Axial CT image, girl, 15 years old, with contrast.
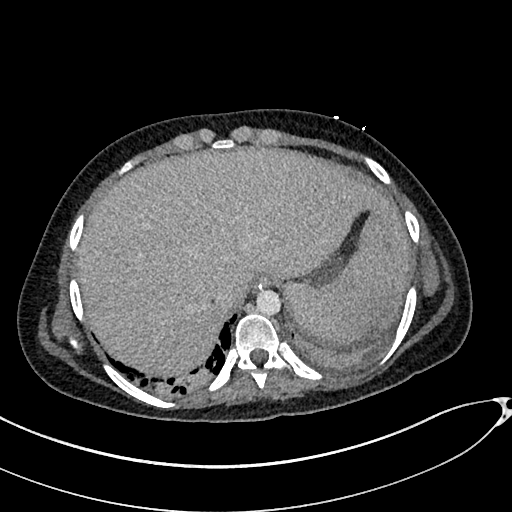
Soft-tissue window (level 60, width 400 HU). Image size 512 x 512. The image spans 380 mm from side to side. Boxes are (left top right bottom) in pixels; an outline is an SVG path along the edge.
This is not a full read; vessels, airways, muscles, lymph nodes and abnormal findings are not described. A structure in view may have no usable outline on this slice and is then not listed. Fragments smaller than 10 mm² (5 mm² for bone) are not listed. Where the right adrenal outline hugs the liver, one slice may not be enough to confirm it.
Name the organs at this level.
Liver, right lung, esophagus, spinal canal, spleen and stomach.
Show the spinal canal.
At (250 348 268 365).
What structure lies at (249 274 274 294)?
Esophagus.
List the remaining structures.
Liver: outline M234 146L276 147L303 152L369 177L389 195L400 214L409 241L410 262L406 264L400 240L386 217L376 209H368L356 218L335 251L314 269L300 276L278 280L268 272L253 275L247 282L244 302L223 324L211 353L201 364L173 377H151L110 354L85 319L82 295L72 267L82 229L98 198L128 172L175 154Z
Right lung: (220 327 229 346)
Spleen: outline M373 211L387 222L401 251L405 283L399 311L390 327L367 346L350 350L325 347L312 340L296 324L284 302L282 283L292 281L314 289L330 283L350 261L362 227Z
Stomach: outline M340 249L346 254L347 259L338 272L328 282L318 287H315L306 283L303 280L305 277L322 266Z
Skeleton: outline M80 216L83 217L81 233L77 244L73 249L70 246L69 237L74 224Z; (69 280 82 319); outline M106 365L117 372L125 380L142 391L164 402H169L173 405L169 407H160L152 405L134 397L122 389L109 376L104 367Z; (121 163 131 172); outline M251 314H257L267 319L275 331L278 342H285L304 364L321 377L310 379L298 375L284 358L279 345L276 353L285 365L280 368H265L264 364L268 360L269 353L263 347L258 346L249 352V359L255 366L254 369H242L239 367L240 356L238 355L229 372L228 379L218 388L211 390L209 387L222 369L228 353L236 347L238 324L243 318Z; (213 140 233 147); (252 373 266 388); outline M367 158L378 164L385 171L389 178L388 183L381 180L373 172L366 161Z; outline M412 288L415 291L416 301L411 321L401 341L390 356L382 362L396 339L397 330L404 312L406 297L410 289Z; (405 212 419 241)
Outer skin contour: outline M267 108L312 112L351 124L382 144L423 186L453 231L467 267L471 319L459 348L440 363L359 401L316 413L263 421L196 420L179 423L144 419L73 399L47 384L32 368L22 349L18 334V304L46 227L72 181L108 145L150 124L182 116Z